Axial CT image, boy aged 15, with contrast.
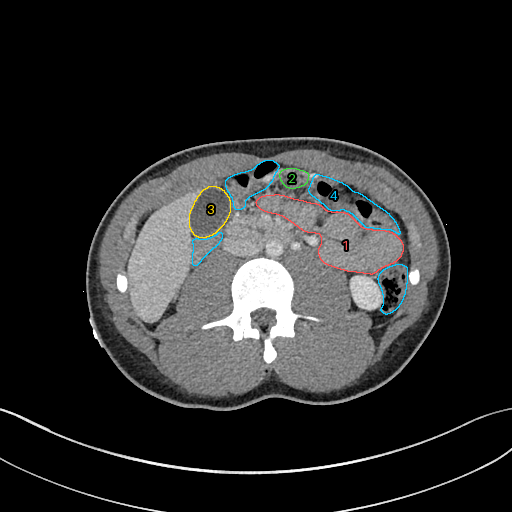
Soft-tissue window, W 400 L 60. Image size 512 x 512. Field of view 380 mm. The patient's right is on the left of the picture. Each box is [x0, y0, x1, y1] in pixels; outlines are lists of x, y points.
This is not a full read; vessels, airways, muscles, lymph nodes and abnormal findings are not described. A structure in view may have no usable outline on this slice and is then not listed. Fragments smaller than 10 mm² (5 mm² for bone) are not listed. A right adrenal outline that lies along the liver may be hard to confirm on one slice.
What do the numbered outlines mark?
1: small intestine
2: stomach
3: gallbladder
4: large intestine
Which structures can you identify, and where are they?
Liver: outline 196,190 199,191 187,213 189,267 161,315 153,321 144,321 134,308 128,285 128,261 132,248 141,229 158,209. The gallbladder is at [189, 186, 230, 237]. Large intestine at outline 218,232 222,233 222,238 219,243 197,265 193,265 192,240 195,238 206,239 215,235; outline 264,160 273,160 279,165 272,181 265,189 250,196 245,201 245,206 243,208 235,209 232,198 226,189 225,180 234,174 252,169; outline 315,174 342,182 353,191 365,196 389,213 396,222 400,233 398,234 390,229 365,227 348,211 343,209 328,209 308,191; [377, 264, 407, 314]. Duodenum: [225, 215, 291, 241]. Small intestine at outline 274,194 316,203 328,211 347,213 367,229 392,232 403,244 401,256 372,274 328,265 318,254 321,243 318,233 304,231 283,216 264,211 256,205 259,197. Stomach: [279, 168, 309, 188]. Left kidney: [349, 274, 381, 310]. Bones: [117, 274, 127, 291]; outline 257,258 276,261 290,275 293,283 290,309 294,314 308,315 320,320 317,322 297,317 293,325 293,337 272,338 270,341 276,356 269,363 263,357 264,341 270,336 270,330 277,321 274,309 259,307 250,312 250,326 259,333 256,339 243,336 235,340 233,330 227,325 203,327 227,317 232,312 231,286 234,276 242,265; [409, 270, 419, 283]. The skin surface is at outline 299,136 329,138 367,148 399,167 429,199 441,220 449,247 447,292 431,330 394,377 368,393 339,403 319,405 270,397 236,409 215,410 176,405 144,391 116,366 97,340 90,322 86,269 90,246 104,214 137,175 171,154 214,142.